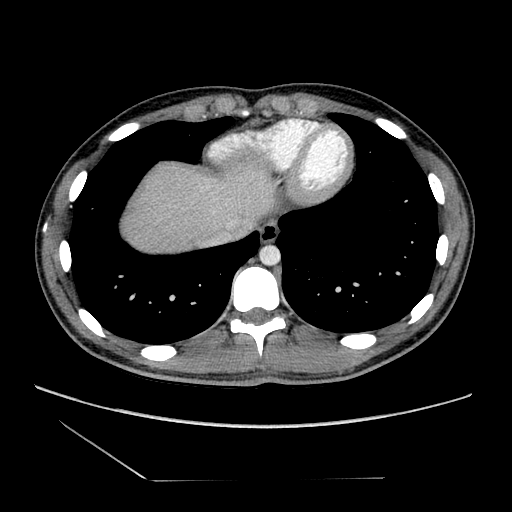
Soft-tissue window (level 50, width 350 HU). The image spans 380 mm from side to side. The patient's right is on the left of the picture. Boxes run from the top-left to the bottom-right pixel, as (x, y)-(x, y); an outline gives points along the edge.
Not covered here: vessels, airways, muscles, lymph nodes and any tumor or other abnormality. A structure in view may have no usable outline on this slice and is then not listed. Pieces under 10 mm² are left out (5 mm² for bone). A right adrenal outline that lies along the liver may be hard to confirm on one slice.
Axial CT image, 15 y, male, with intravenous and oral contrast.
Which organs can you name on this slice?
Spinal canal, right lung, left lung, heart, esophagus and liver.
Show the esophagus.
At (260, 221)-(277, 243); 1.9 cm².
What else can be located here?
- Spinal canal: (247, 307)-(266, 323)
- Right lung: outline (225, 117) (231, 118) (232, 123) (203, 144) (195, 161) (158, 159) (141, 176) (117, 216) (115, 229) (127, 246) (144, 256) (162, 258) (207, 250) (238, 242) (254, 232) (258, 234) (257, 250) (236, 269) (225, 306) (204, 329) (167, 343) (145, 343) (118, 335) (107, 329) (84, 306) (78, 293) (70, 249) (76, 200) (89, 174) (117, 142) (159, 122) (173, 120) (197, 124) with a hole (133, 292) (136, 296) (129, 302) (127, 298) with a hole (171, 293) (176, 295) (172, 302) (167, 298); 114.4 cm²
- Left lung: outline (333, 114) (355, 116) (401, 141) (427, 179) (435, 201) (437, 242) (427, 289) (403, 316) (375, 329) (332, 331) (314, 325) (294, 310) (282, 287) (282, 253) (276, 244) (282, 230) (278, 221) (289, 212) (306, 210) (329, 201) (354, 178) (356, 146) (348, 132) (331, 117) with a hole (353, 281) (358, 281) (360, 286) (355, 288) (351, 284) with a hole (337, 285) (342, 287) (338, 294) (333, 290); 126.0 cm²
- Heart: outline (286, 118) (333, 122) (353, 144) (354, 159) (349, 177) (337, 192) (320, 203) (301, 205) (291, 200) (282, 177) (254, 156) (218, 166) (206, 160) (205, 149) (212, 140) (239, 130) (262, 130); 42.8 cm²
- Liver: outline (243, 161) (265, 168) (272, 175) (276, 187) (271, 213) (243, 236) (222, 244) (162, 254) (139, 251) (124, 239) (123, 226) (128, 213) (144, 186) (161, 167) (183, 167) (203, 176) (222, 179); 57.4 cm²
- Bones: (59, 241)-(71, 271); outline (81, 172) (86, 173) (85, 181) (77, 196) (73, 200) (70, 200) (69, 192) (71, 185); outline (81, 309) (85, 310) (97, 321) (103, 333) (102, 336) (93, 332) (82, 321) (79, 316) (79, 311); outline (130, 123) (137, 124) (137, 128) (134, 131) (117, 140) (111, 140) (109, 138) (117, 129) (123, 125); (142, 345)-(175, 361); outline (275, 318) (281, 318) (284, 321) (285, 326) (270, 331) (263, 337) (261, 353) (258, 351) (256, 342) (251, 335) (243, 332) (233, 332) (230, 327) (230, 322) (232, 320) (239, 320) (245, 324) (252, 323) (254, 325) (261, 325); (233, 267)-(279, 311); (341, 333)-(375, 349); outline (379, 118) (395, 124) (402, 130) (405, 136) (396, 137) (386, 131) (376, 121); outline (429, 294) (431, 294) (433, 297) (430, 306) (417, 320) (410, 323) (410, 320) (412, 318) (411, 312) (413, 308) (424, 297); outline (430, 174) (433, 174) (439, 180) (442, 186) (444, 192) (443, 203) (439, 202) (434, 196) (428, 179); (436, 235)-(448, 264)
- Skin surface: outline (296, 82) (344, 86) (385, 102) (427, 133) (458, 170) (471, 200) (475, 231) (463, 283) (443, 321) (416, 347) (385, 365) (351, 379) (318, 385) (274, 384) (238, 389) (167, 383) (126, 373) (86, 352) (69, 336) (52, 312) (38, 278) (34, 253) (36, 227) (44, 200) (69, 157) (112, 118) (160, 94) (201, 86) (267, 88)